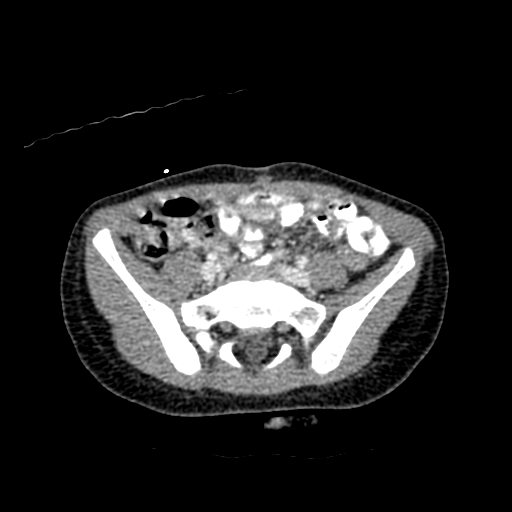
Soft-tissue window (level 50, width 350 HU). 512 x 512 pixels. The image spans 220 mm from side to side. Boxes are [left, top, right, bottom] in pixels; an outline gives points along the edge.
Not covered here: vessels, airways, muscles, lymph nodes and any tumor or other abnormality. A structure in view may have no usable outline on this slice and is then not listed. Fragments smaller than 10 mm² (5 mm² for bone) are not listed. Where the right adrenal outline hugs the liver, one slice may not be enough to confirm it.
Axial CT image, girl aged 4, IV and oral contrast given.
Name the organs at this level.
Small intestine and large intestine.
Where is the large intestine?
Outline 178,195 212,200 209,224 195,233 184,235 166,258 150,260 143,257 135,244 134,221 139,213 150,204; [334, 243, 367, 269].
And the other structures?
- Small intestine: outline 252,188 298,197 351,200 361,216 373,218 381,225 389,246 382,254 371,258 352,244 345,232 340,239 324,241 315,230 294,228 272,237 269,245 281,257 262,266 246,260 227,264 214,253 194,251 190,240 214,223 215,203
- Bones: outline 105,228 109,231 121,262 133,279 149,296 166,305 173,312 180,330 198,356 200,367 192,374 181,372 175,367 140,303 94,245 93,239 99,231; outline 265,280 282,283 324,307 325,317 314,333 306,340 300,331 284,320 278,320 269,327 246,328 221,320 203,330 212,342 209,351 205,350 196,339 202,330 184,322 182,304 211,296 230,282 259,284; [219, 343, 239, 367]; [268, 344, 290, 367]; outline 407,248 413,254 414,265 398,278 373,305 352,336 339,363 325,373 317,372 311,365 312,353 329,333 338,314 343,309 358,302 382,282 393,270
- Skin surface: outline 281,162 312,164 358,180 415,204 434,220 443,238 447,257 447,300 439,332 423,359 403,382 375,401 317,413 287,425 273,425 250,415 169,415 130,402 104,387 76,353 61,307 62,263 79,217 89,206 106,196 201,166